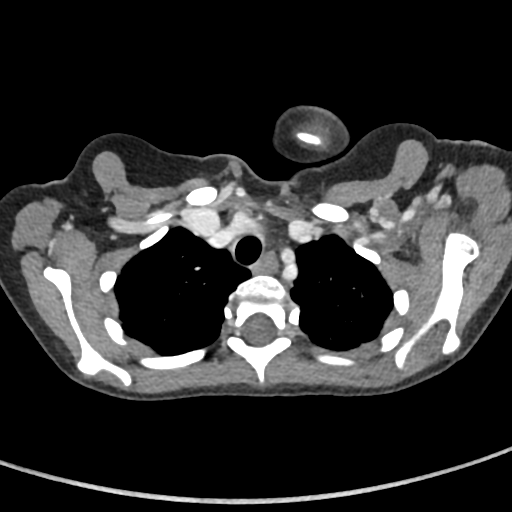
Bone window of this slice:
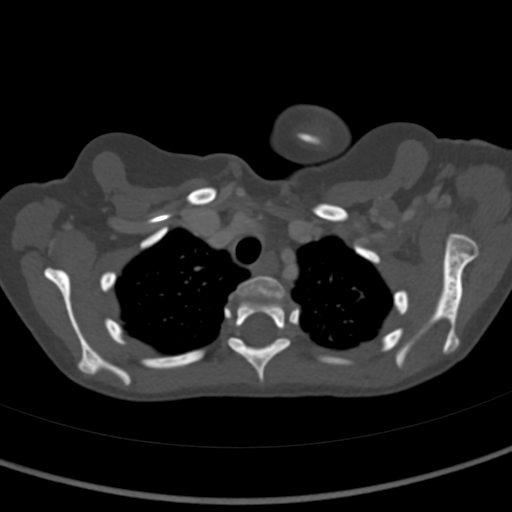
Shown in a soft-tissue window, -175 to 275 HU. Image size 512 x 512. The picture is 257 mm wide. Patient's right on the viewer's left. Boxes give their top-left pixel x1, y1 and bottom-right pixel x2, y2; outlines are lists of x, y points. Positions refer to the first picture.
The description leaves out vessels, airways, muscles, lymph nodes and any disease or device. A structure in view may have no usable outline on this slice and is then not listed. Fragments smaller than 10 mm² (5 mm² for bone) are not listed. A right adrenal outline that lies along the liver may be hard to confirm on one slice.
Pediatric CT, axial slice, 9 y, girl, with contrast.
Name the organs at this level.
Spinal canal, right lung, left lung and esophagus.
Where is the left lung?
Outline [327, 236, 337, 237, 366, 260, 377, 271, 391, 295, 391, 307, 376, 335, 345, 349, 318, 344, 302, 328, 302, 307, 292, 298, 292, 290, 300, 275, 298, 249].
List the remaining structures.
- Spinal canal: outline [255, 312, 264, 312, 267, 314, 272, 319, 275, 327, 273, 337, 266, 345, 262, 347, 253, 346, 246, 339, 243, 332, 243, 324, 245, 320]
- Right lung: outline [175, 228, 186, 230, 213, 250, 224, 250, 235, 265, 248, 272, 248, 277, 227, 295, 219, 332, 210, 343, 180, 353, 163, 353, 124, 328, 126, 322, 116, 294, 116, 281, 129, 262]
- Esophagus: x1=260 y1=250 x2=278 y2=274
- Skeleton: outline [47, 267, 61, 269, 68, 274, 70, 278, 70, 299, 72, 310, 82, 335, 90, 346, 106, 361, 128, 373, 131, 380, 128, 385, 124, 384, 119, 377, 106, 369, 100, 369, 94, 374, 87, 374, 80, 370, 77, 365, 81, 359, 81, 346, 70, 323, 61, 292, 43, 274]; x1=99 y1=271 x2=116 y2=292; x1=104 y1=318 x2=125 y2=345; x1=140 y1=226 x2=167 y2=248; outline [196, 350, 203, 351, 202, 357, 197, 361, 182, 367, 156, 369, 148, 367, 141, 362, 144, 358, 178, 356]; outline [200, 187, 214, 188, 216, 191, 215, 199, 210, 203, 204, 205, 190, 204, 187, 201, 186, 197, 191, 191]; outline [231, 337, 239, 338, 247, 346, 256, 348, 266, 346, 281, 337, 287, 338, 290, 341, 290, 344, 285, 349, 277, 353, 266, 364, 263, 372, 263, 380, 261, 381, 253, 366, 243, 356, 234, 351, 228, 345, 227, 341]; outline [256, 276, 269, 276, 275, 279, 285, 292, 280, 303, 284, 311, 285, 326, 282, 329, 274, 323, 270, 316, 261, 311, 256, 311, 249, 315, 241, 325, 237, 326, 235, 324, 237, 317, 236, 311, 240, 304, 238, 295, 235, 292, 241, 284]; x1=289 y1=307 x2=299 y2=324; x1=298 y1=133 x2=319 y2=143; outline [321, 203, 328, 203, 340, 206, 346, 211, 348, 215, 347, 218, 343, 221, 334, 222, 317, 216, 312, 210, 314, 207]; x1=319 y1=356 x2=352 y2=365; x1=354 y1=243 x2=380 y2=263; x1=382 y1=328 x2=403 y2=351; x1=394 y1=290 x2=408 y2=314; outline [451, 233, 467, 236, 478, 247, 477, 256, 466, 264, 462, 273, 463, 293, 455, 323, 455, 334, 459, 344, 452, 351, 443, 352, 442, 348, 451, 324, 446, 318, 439, 319, 414, 341, 402, 366, 399, 367, 395, 361, 396, 353, 420, 330, 434, 312, 442, 290, 442, 263, 446, 240]
- Outer skin contour: outline [298, 106, 323, 108, 354, 134, 404, 123, 445, 138, 478, 140, 510, 148, 510, 298, 473, 347, 455, 364, 425, 381, 399, 391, 367, 396, 203, 396, 143, 401, 106, 395, 67, 376, 1, 294, 1, 194, 25, 184, 63, 175, 92, 141, 109, 134, 135, 136, 170, 152, 231, 155, 265, 177, 278, 178, 289, 171, 290, 165, 276, 145, 276, 125, 283, 114]